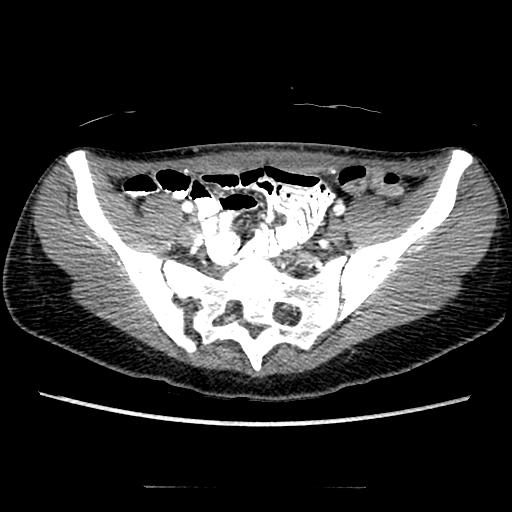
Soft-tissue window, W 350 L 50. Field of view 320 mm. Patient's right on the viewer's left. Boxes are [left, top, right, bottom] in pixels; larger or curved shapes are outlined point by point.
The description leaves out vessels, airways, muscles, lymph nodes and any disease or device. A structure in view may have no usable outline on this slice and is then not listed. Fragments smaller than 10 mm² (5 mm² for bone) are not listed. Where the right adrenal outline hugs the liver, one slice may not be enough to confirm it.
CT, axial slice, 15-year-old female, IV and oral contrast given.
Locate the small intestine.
Outline 262,164 314,174 325,182 335,198 317,229 303,243 278,256 247,253 228,265 220,265 208,256 196,205 188,198 176,197 161,188 152,173 161,168 189,175 230,173.
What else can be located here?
Large intestine: outline 142,171 146,171 151,174 159,192 141,198 131,198 123,194 119,189 120,182 125,177; outline 356,164 378,166 398,173 404,179 403,194 399,196 383,196 373,191 365,190 354,196 348,195 337,184 335,177 336,171 341,166
Skeleton: outline 456,150 467,153 471,161 459,177 453,206 443,221 410,244 397,260 395,268 377,287 353,311 342,319 336,319 319,333 310,346 303,348 284,341 276,343 262,356 258,369 253,367 236,340 216,338 207,343 203,340 194,327 194,318 203,306 197,297 181,297 176,293 171,296 172,303 182,312 183,334 195,348 187,350 166,333 132,283 115,249 98,236 80,214 76,181 67,162 70,154 83,152 95,197 105,218 120,239 136,251 152,254 162,262 172,260 216,280 222,279 245,255 258,253 266,257 277,271 306,280 321,274 331,260 341,256 348,259 362,247 403,234 430,206 with a hole 230,299 242,303 248,320 266,323 269,327 253,339 235,322 213,326 212,320 with a hole 277,301 291,303 301,309 302,317 295,326 285,326 273,320 271,311
Outer skin contour: outline 223,142 314,142 398,152 452,146 470,151 495,180 510,213 510,297 500,321 481,337 406,373 322,397 283,402 209,397 123,375 35,337 18,325 1,297 1,263 28,196 60,155 79,147 145,152